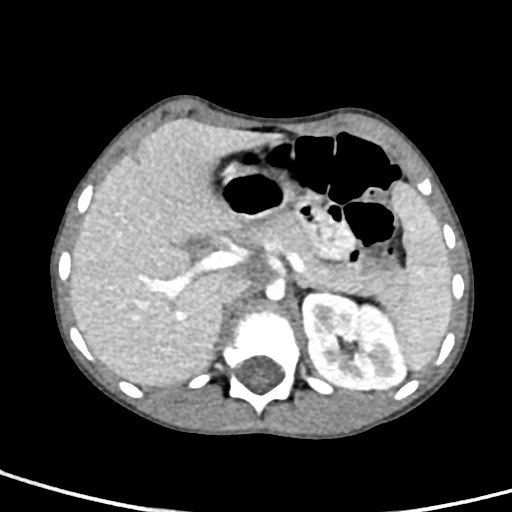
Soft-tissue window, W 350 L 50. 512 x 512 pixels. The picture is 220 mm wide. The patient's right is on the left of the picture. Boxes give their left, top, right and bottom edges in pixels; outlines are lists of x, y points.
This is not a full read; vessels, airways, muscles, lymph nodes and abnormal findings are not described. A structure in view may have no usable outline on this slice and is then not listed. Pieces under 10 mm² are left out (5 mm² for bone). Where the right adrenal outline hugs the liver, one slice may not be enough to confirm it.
Pediatric CT, axial slice, 5 y, male, contrast given.
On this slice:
[{"structure": "vertebral canal", "location": ["left=239, top=357, right=281, bottom=392"]},
{"structure": "liver", "location": ["outline (176, 119) (191, 119) (218, 128) (277, 133) (284, 137) (225, 154) (215, 161) (212, 170) (215, 193) (224, 210) (242, 221) (240, 225) (216, 235) (191, 235) (180, 246) (188, 255) (189, 264) (176, 277) (153, 277) (144, 271) (137, 276) (151, 292) (166, 293) (173, 301) (187, 286) (202, 277) (224, 272) (234, 274) (219, 289) (221, 306) (217, 338) (209, 365) (176, 385) (151, 387) (122, 377) (92, 351) (72, 311) (70, 278) (76, 240) (100, 183) (119, 161) (136, 153) (145, 136)"], "area": "area 58.0 cm²"},
{"structure": "gallbladder", "location": ["left=183, top=237, right=210, bottom=254"]},
{"structure": "spleen", "location": ["outline (398, 184) (411, 187) (437, 222) (451, 283) (452, 306) (445, 333) (434, 355) (418, 371) (409, 367) (397, 336) (408, 285) (403, 227) (392, 198)"], "area": "area 13.3 cm²"},
{"structure": "stomach", "location": ["outline (244, 170) (264, 172) (286, 181) (295, 192) (293, 203) (278, 213) (259, 219) (247, 219) (230, 212) (218, 193) (220, 183) (228, 174)"], "area": "area 5.5 cm²"},
{"structure": "pancreas", "location": ["outline (287, 211) (294, 215) (311, 251) (319, 261) (335, 266) (352, 266) (362, 276) (392, 271) (405, 273) (404, 303) (396, 325) (375, 298) (338, 291) (310, 280) (305, 274) (306, 264) (297, 252) (289, 251) (274, 241) (261, 249) (254, 249) (240, 245) (231, 238) (234, 230) (274, 218)"], "area": "area 9.3 cm²"},
{"structure": "small bowel", "location": ["outline (303, 194) (324, 196) (341, 208) (344, 223) (351, 237) (367, 256) (360, 269) (350, 263) (325, 261) (316, 255) (294, 212) (296, 201)"], "area": "area 5.7 cm²"},
{"structure": "large bowel", "location": ["outline (340, 130) (378, 142) (403, 169) (403, 179) (393, 185) (389, 196) (398, 220) (396, 259) (378, 257) (363, 249) (346, 223) (342, 206) (326, 195) (302, 189) (283, 173) (245, 167) (239, 160) (243, 152) (299, 134) (334, 134)"], "area": "area 19.0 cm²"},
{"structure": "left adrenal", "location": ["left=298, top=279, right=307, bottom=288"]},
{"structure": "left kidney", "location": ["outline (312, 293) (341, 296) (358, 306) (369, 304) (383, 312) (391, 322) (405, 363) (403, 380) (392, 387) (364, 390) (341, 387) (323, 377) (310, 358) (302, 317) (304, 299)"], "area": "area 14.2 cm²"},
{"structure": "bone", "location": ["left=59, top=253, right=70, bottom=279", "left=70, top=328, right=91, bottom=358", "left=78, top=187, right=91, bottom=211", "left=120, top=382, right=141, bottom=397", "left=190, top=375, right=207, bottom=387", "outline (264, 312) (283, 318) (288, 323) (298, 355) (286, 397) (272, 399) (258, 410) (246, 399) (230, 394) (232, 379) (237, 380) (252, 393) (261, 396) (284, 380) (285, 370) (278, 362) (264, 354) (252, 355) (232, 366) (226, 360) (224, 352) (227, 348) (236, 346) (240, 324) (249, 316)", "left=308, top=378, right=331, bottom=393", "left=396, top=380, right=417, bottom=399", "left=418, top=180, right=430, bottom=193", "left=437, top=334, right=453, bottom=363", "left=444, top=225, right=455, bottom=247", "left=452, top=275, right=463, bottom=297"]},
{"structure": "body surface (skin)", "location": ["outline (179, 95) (196, 96) (232, 110) (268, 117) (298, 117) (340, 108) (363, 109) (391, 122) (423, 154) (460, 221) (471, 257) (474, 282) (473, 316) (463, 353) (448, 378) (427, 399) (395, 419) (348, 437) (304, 439) (266, 434) (200, 435) (159, 425) (130, 411) (98, 389) (78, 368) (60, 335) (50, 285) (51, 252) (62, 215) (80, 179) (111, 139) (148, 107)"]}]